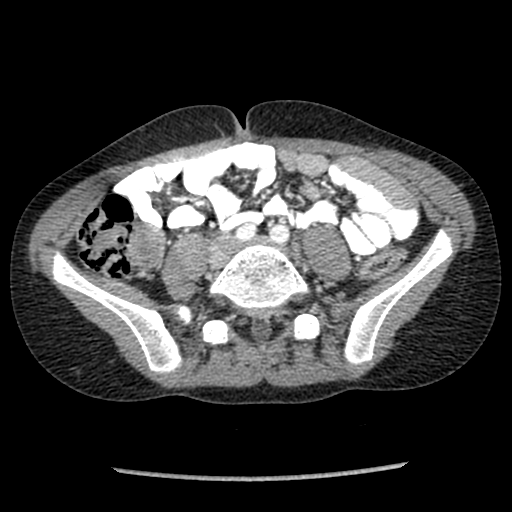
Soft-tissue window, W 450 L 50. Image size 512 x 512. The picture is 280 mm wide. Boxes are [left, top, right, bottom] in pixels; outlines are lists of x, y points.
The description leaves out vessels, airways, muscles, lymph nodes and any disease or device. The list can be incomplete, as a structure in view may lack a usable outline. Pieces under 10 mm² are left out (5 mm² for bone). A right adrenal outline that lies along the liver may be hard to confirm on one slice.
Pediatric CT, axial slice, male aged 12, with intravenous and oral contrast.
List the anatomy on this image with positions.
- Small bowel: outline 243,142 317,154 327,160 343,155 364,158 389,173 415,195 418,223 406,238 392,237 387,245 370,254 353,252 341,228 334,223 314,221 306,229 296,229 284,213 266,216 260,223 250,221 222,231 210,201 189,192 180,172 161,190 149,192 152,206 162,218 161,226 166,235 162,259 153,268 136,264 130,252 130,242 140,218 131,199 112,189 139,168 189,160; [166, 204, 204, 228]; area 61.3 cm²
- Large bowel: outline 110,193 124,197 131,203 135,212 135,221 128,243 128,252 134,269 131,275 123,280 106,277 87,268 80,259 76,239 78,228 88,212 104,195; [358, 247, 406, 280]; area 14.9 cm²
- Bone: outline 56,253 59,253 77,273 100,289 137,308 157,312 177,347 180,361 176,370 166,376 154,372 148,364 137,337 124,320 92,297 58,282 53,274; [178, 306, 190, 322]; [203, 320, 227, 343]; outline 259,244 279,249 306,284 306,291 292,293 281,303 265,307 243,307 223,293 210,291 216,278 238,252 248,246; [294, 313, 319, 338]; outline 440,230 443,230 450,239 452,252 417,281 390,308 377,331 376,345 371,358 358,363 349,361 345,349 356,312 361,306 405,276 427,252
- Body surface (skin): outline 274,100 308,101 346,112 449,158 475,181 492,217 501,271 495,317 477,351 457,370 427,385 403,390 347,391 304,403 218,404 177,396 110,401 80,393 56,379 26,345 11,300 12,243 20,217 30,201 65,171 166,112 187,106 214,105 241,114